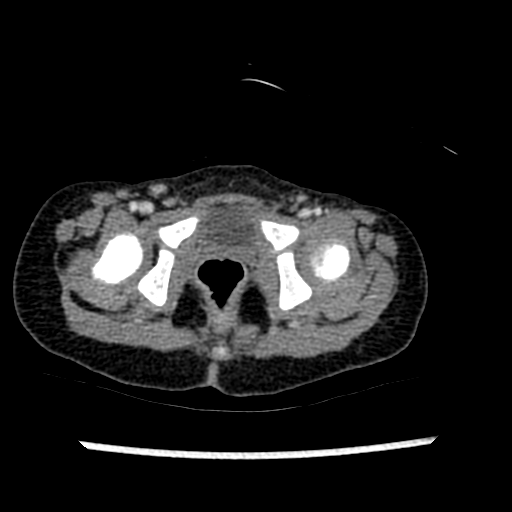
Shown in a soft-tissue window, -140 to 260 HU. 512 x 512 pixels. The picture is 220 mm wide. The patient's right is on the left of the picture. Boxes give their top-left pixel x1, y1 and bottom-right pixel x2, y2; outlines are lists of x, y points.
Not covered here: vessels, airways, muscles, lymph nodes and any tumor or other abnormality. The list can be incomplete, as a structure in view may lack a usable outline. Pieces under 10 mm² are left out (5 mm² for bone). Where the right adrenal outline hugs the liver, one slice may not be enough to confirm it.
Transverse CT slice, female under 2 years old, IV and oral contrast given.
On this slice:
[{"structure": "right proximal femur", "location": ["x1=94 y1=235 x2=141 y2=281"], "area": "about 2.8 cm² on this slice"},
{"structure": "rectum", "location": ["x1=195 y1=259 x2=246 y2=310"], "area": "about 3.8 cm² on this slice"},
{"structure": "urinary bladder", "location": ["x1=197 y1=204 x2=258 y2=249"], "area": "about 4.3 cm² on this slice"},
{"structure": "left femoral head", "location": ["x1=316 y1=247 x2=347 y2=278"], "area": "about 1.3 cm² on this slice"},
{"structure": "other bones", "location": ["outline [163, 249, 169, 251, 173, 255, 173, 263, 168, 279, 166, 299, 164, 303, 160, 306, 152, 303, 138, 289, 137, 286, 141, 279, 157, 264, 159, 253]", "outline [190, 217, 193, 217, 196, 220, 193, 231, 187, 237, 184, 238, 176, 247, 174, 248, 167, 245, 160, 237, 159, 230, 161, 228, 171, 226, 181, 220]", "x1=262 y1=221 x2=298 y2=251", "x1=277 y1=252 x2=311 y2=310"]},
{"structure": "outer skin contour", "location": ["outline [212, 162, 257, 166, 292, 182, 341, 194, 396, 216, 417, 241, 427, 272, 427, 297, 410, 341, 398, 353, 378, 363, 259, 397, 234, 397, 212, 386, 191, 391, 132, 387, 89, 371, 38, 343, 24, 328, 16, 312, 12, 282, 20, 247, 42, 205, 59, 190, 78, 182, 140, 182, 153, 176, 159, 179, 167, 177, 172, 172, 182, 174, 194, 166]"]}]